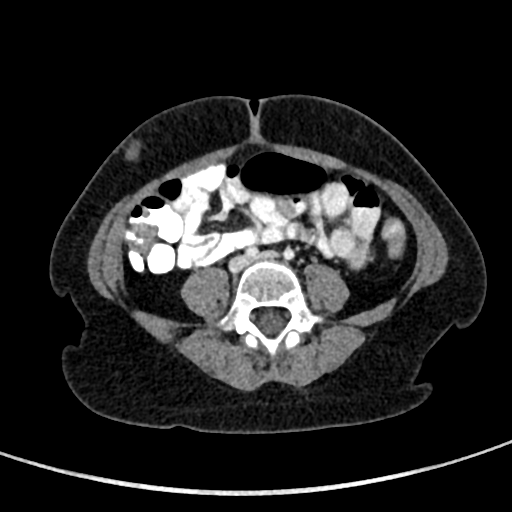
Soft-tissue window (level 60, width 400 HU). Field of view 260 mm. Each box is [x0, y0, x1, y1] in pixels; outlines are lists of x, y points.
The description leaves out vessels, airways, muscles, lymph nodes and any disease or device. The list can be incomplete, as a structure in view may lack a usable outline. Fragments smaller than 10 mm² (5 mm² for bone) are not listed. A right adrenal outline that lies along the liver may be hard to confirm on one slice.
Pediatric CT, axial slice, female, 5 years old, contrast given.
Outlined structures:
The large intestine is at outline 173,177 178,177 182,181 180,195 168,202 182,219 182,234 172,245 174,266 171,270 159,274 152,273 146,267 140,272 135,271 128,260 128,246 123,240 130,209 145,196 155,194 156,188 162,181; outline 263,150 282,152 321,165 327,172 328,180 317,189 299,195 271,195 252,191 241,183 240,168 247,158; [381, 216, 406, 260]. Small intestine: outline 233,163 239,166 237,179 244,189 269,197 305,196 337,182 344,172 357,176 366,184 373,184 381,198 382,208 364,266 353,271 340,256 326,258 311,243 291,238 242,247 203,267 178,266 177,251 184,233 184,217 170,204 182,195 183,179 217,164 with a hole 215,190 219,192 222,209 208,216 207,221 224,221 231,209 237,209 253,222 240,231 199,234 197,227 204,213 211,209 209,196 with a hole 344,211 348,214 342,224 328,236 322,219 326,217 331,221. Bones: outline 269,262 282,265 293,273 309,313 319,318 309,330 297,333 299,340 291,347 286,346 287,332 273,353 257,336 254,337 256,345 248,345 245,340 249,333 247,330 240,334 235,329 224,331 215,325 234,304 244,272 255,264. Skin surface at outline 282,94 319,96 350,106 389,131 420,162 460,213 481,251 486,290 479,313 470,323 445,335 429,353 424,366 426,393 423,400 406,413 375,423 292,433 235,435 146,428 95,413 74,395 62,370 64,352 80,328 76,311 54,288 49,273 52,247 64,218 112,150 155,114 208,96 258,100.